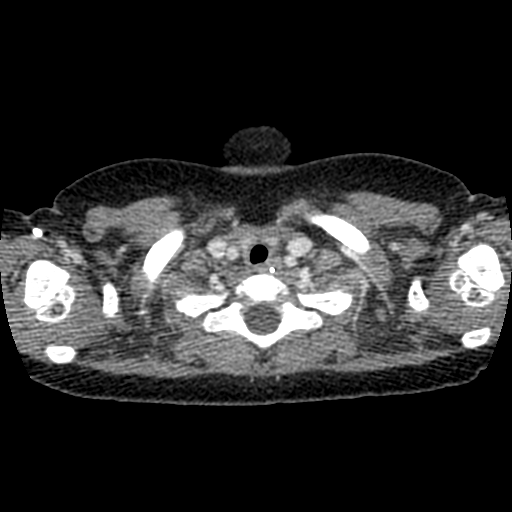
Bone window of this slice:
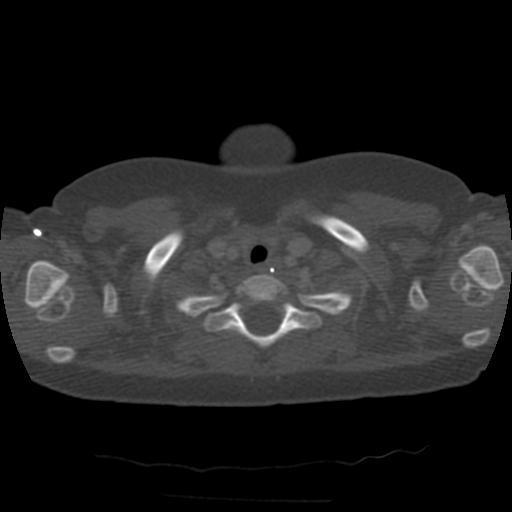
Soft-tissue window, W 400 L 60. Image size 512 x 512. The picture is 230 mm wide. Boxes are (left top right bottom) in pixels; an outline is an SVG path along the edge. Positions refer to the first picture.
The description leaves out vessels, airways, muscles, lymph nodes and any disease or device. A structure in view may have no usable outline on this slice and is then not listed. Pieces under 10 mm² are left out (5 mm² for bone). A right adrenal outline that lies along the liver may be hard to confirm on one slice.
CT, axial slice, boy, 3 years old, IV and oral contrast given.
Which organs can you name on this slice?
Spinal canal and esophagus.
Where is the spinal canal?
At (246 304 279 332).
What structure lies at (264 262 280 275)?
Esophagus.
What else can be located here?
- Bones: (24 260 74 322); (46 345 74 362); (103 284 117 316); outline M173 230L181 231L183 236L181 244L154 281L151 282L145 274V272L143 271L146 255L151 247L157 241Z; (176 294 226 317); outline M234 302L242 306L239 309L240 315L248 330L256 335L270 334L278 328L283 313L280 310L285 302H290L295 307L307 312H315L321 318V324L309 329L292 330L265 347H261L234 331H208L205 329L203 323L209 313L218 312Z; (236 274 287 301); (298 290 351 314); outline M317 215L335 216L351 224L359 230L365 237L369 246L368 249L363 253H358L345 246L320 225L311 220L313 216Z; (409 280 428 311); (450 244 504 305); (462 328 489 347)
- Skin surface: outline M255 127L275 131L302 158L374 152L417 160L448 172L474 190L500 200L510 210L511 280L507 300L510 304L493 349L480 372L465 383L422 393L252 406L90 399L63 393L39 382L20 354L1 304V217L43 206L82 176L117 162L139 158L213 160L236 134Z